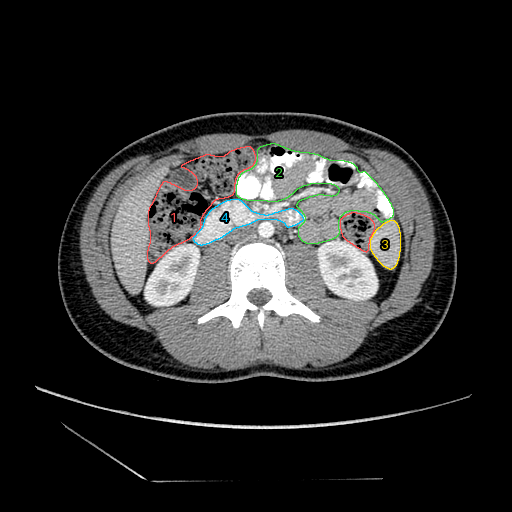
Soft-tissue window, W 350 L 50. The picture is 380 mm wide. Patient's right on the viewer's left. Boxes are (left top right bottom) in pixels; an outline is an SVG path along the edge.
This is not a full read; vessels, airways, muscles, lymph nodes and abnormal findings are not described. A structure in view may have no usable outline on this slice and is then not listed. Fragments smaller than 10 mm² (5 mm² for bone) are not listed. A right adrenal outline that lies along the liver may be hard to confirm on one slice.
CT, axial slice, male aged 15, with intravenous and oral contrast.
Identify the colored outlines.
1: large intestine
2: small intestine
3: spleen
4: duodenum
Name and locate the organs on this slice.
Liver: outline M178 160L181 162L166 172L147 207L144 278L139 292L131 294L122 284L112 257L110 248L112 222L123 199L139 181L158 168Z; about 20.4 cm² on this slice
Right kidney: outline M183 244H194L200 249V259L191 289L182 299L173 305L160 307L151 305L143 294L149 276L157 263L167 253Z; about 13.7 cm² on this slice
Large intestine: outline M245 146L253 149L255 161L237 175L233 194L216 199L203 214L200 228L193 236L150 263L147 259L150 242L148 210L162 182L167 181L191 190L197 184L196 177L181 167L182 164L205 154L223 156Z; outline M351 212L363 214L369 217L374 223V230L369 238L368 250L366 252L353 245L342 236L340 229V219Z; about 36.2 cm² on this slice
Gallbladder: outline M176 168H183L189 172L193 176L195 184L192 187L187 188L171 181L169 178L170 173Z; about 2.1 cm² on this slice
Duodenum: outline M230 199H239L252 211L265 215L293 208L302 215L303 220L287 227L283 222L276 219H258L249 224L236 227L222 237L209 243L200 245L194 242L193 237L202 227L208 212L218 204Z; about 11.8 cm² on this slice
Small intestine: outline M270 143L353 163L384 192L393 208L392 217L381 222L369 212L350 210L339 218L336 237L318 243L302 241L298 227L305 217L296 206L297 202L317 194L335 195L339 189L330 183H311L278 201L238 197V177L256 163L257 149Z; about 44.0 cm² on this slice
Left kidney: outline M329 241H343L359 250L370 260L378 281L377 291L371 298L365 300L347 299L327 287L320 272L317 251L320 245Z; about 15.2 cm² on this slice
Spleen: outline M389 220H394L397 223L400 232L399 257L396 265L391 269L383 266L377 260L370 249V239L373 233L378 227Z; about 6.4 cm² on this slice
Skeleton: outline M249 244H266L282 253L285 287L290 295L318 317L316 321L296 313L281 315L266 309L265 306L272 295L265 287L259 286L247 293L246 297L254 307L243 314L237 326L222 315L200 322L202 316L229 299L232 291L230 266L234 252Z; (258 314 263 323)
Outer skin contour: outline M222 112H300L327 116L391 140L420 166L449 219L457 271L447 312L433 336L417 352L382 371L337 381H296L264 375L229 383H192L121 365L101 354L79 333L64 306L58 280L60 240L77 196L93 174L130 143L178 122Z